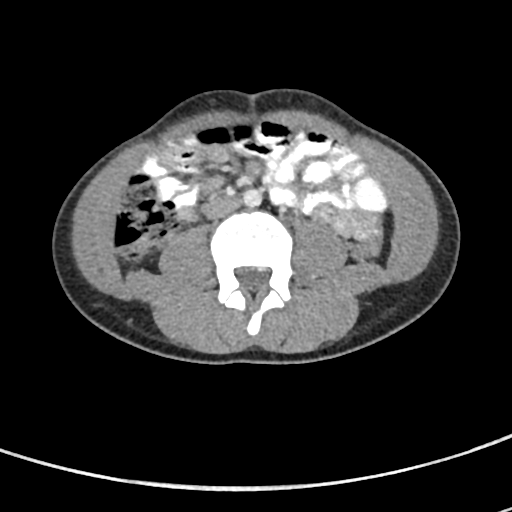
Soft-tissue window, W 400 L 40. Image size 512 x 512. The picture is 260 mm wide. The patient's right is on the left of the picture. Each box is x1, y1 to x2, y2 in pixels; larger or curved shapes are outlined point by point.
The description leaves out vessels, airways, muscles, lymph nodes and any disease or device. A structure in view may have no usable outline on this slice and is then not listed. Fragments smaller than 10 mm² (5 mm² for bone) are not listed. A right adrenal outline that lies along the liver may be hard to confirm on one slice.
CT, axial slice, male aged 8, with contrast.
Anatomy:
[{"structure": "small intestine", "location": ["outline [264, 121, 322, 132, 338, 138, 354, 150, 373, 171, 385, 193, 386, 209, 381, 233, 358, 241, 345, 238, 291, 205, 275, 205, 258, 177, 244, 173, 236, 165, 216, 162, 205, 164, 203, 169, 210, 176, 224, 178, 221, 190, 198, 203, 201, 219, 197, 223, 182, 226, 174, 201, 159, 200, 152, 176, 142, 170, 149, 155, 163, 144, 187, 133, 192, 133, 202, 146, 248, 141, 254, 136, 256, 126]"]},
{"structure": "large intestine", "location": ["outline [140, 173, 147, 174, 151, 178, 158, 202, 173, 203, 177, 212, 178, 225, 174, 233, 151, 256, 143, 261, 129, 264, 122, 261, 116, 252, 114, 231, 128, 183, 134, 174]", "x1=196 y1=124 x2=253 y2=144", "x1=350 y1=237 x2=383 y2=259"]},
{"structure": "bones", "location": ["outline [252, 212, 272, 216, 289, 234, 292, 271, 288, 279, 289, 299, 281, 307, 264, 311, 259, 329, 253, 335, 248, 332, 247, 326, 273, 289, 269, 284, 272, 269, 269, 266, 260, 268, 253, 265, 235, 267, 233, 274, 238, 282, 236, 289, 243, 296, 245, 306, 241, 310, 227, 307, 218, 299, 220, 283, 211, 252, 212, 238, 225, 220, 235, 214]"]},
{"structure": "skin surface", "location": ["outline [271, 88, 296, 88, 323, 96, 403, 144, 437, 175, 451, 197, 459, 222, 457, 262, 438, 300, 415, 321, 372, 345, 331, 359, 293, 364, 205, 364, 170, 359, 124, 343, 87, 320, 63, 291, 52, 258, 56, 217, 75, 183, 113, 147, 194, 94, 220, 89, 255, 91]"]}]